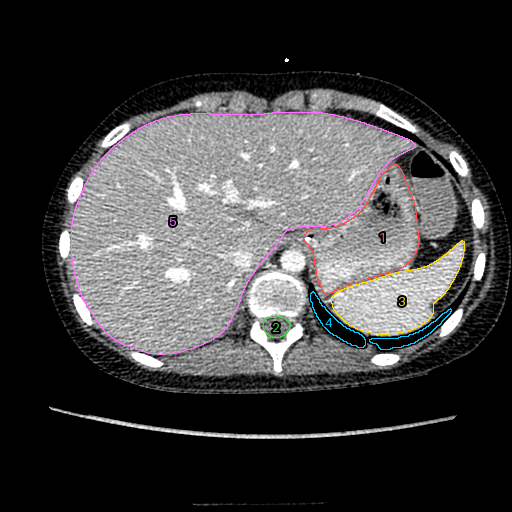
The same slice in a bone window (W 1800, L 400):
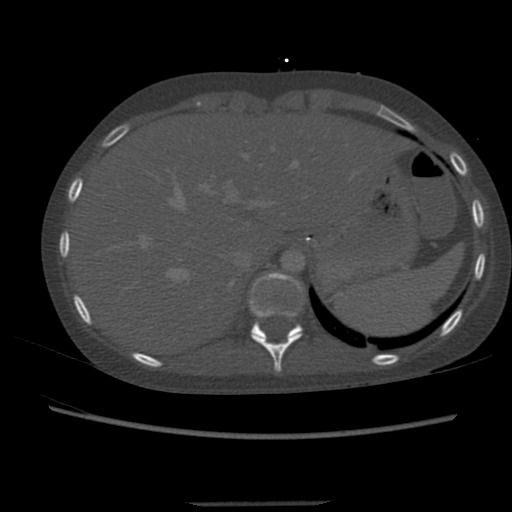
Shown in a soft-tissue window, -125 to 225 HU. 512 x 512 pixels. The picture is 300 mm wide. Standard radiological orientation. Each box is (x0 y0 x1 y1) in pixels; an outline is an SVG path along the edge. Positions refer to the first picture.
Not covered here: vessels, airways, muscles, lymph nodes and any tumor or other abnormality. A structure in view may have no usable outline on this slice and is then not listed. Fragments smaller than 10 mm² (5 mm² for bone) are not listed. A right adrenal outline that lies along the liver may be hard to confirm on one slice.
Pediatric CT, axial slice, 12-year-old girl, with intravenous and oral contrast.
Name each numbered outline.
1: stomach
2: spinal canal
3: spleen
4: left lung
5: liver
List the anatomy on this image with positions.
- Spinal canal: outline M275 316H281L288 320L290 323L287 332L280 337H272L268 335L264 331L262 326L263 320L265 318Z
- Left lung: outline M312 291L315 293L321 304L339 322L347 328L355 332H358L364 337L365 345L363 347H357L355 345H351L343 341L330 333L322 325L316 316L312 307V303L310 301V293Z; outline M450 308V313L439 325L430 333L414 343L404 345L401 347H393L390 349H380L375 343L369 341V339L371 338H397L400 336H407L409 334L417 332L434 321L442 313Z
- Liver: outline M272 112H322L343 116L407 138L415 147L392 159L381 170L359 207L345 219L326 226H298L287 230L250 277L227 327L213 339L191 349L158 354L135 349L112 338L84 302L71 257L74 209L94 167L123 138L161 118L190 113Z
- Spleen: outline M461 240L464 241V251L459 269L448 289L433 304L431 317L421 325L398 333H371L349 325L333 309L331 297L336 292L388 274L426 266Z
- Stomach: outline M393 164L401 169L415 205L419 238L415 254L399 269L325 294L316 276L312 251L303 235L311 229L339 225L356 215L381 175Z
- Large intestine: outline M420 150L428 152L441 165L450 180L455 195V220L451 231L443 237H428L421 229L420 210L409 179L410 160Z
- Bones: (60 233 69 255); (68 179 81 200); (74 296 90 322); (104 125 127 145); (134 353 158 366); outline M256 324L264 332L267 339L273 343L282 342L286 338L290 330L293 328L297 326L301 328L300 336L292 342L285 350L281 359V367L279 370H277L274 367V361L269 352L262 345L253 339L251 335V330L252 327Z; (252 301 272 317); (266 272 286 279); (374 354 396 365); outline M383 106L408 122L411 125V128L407 129L382 117L378 113V111Z; (442 311 461 334); (450 153 466 174); (472 201 483 226); (474 256 484 277)
- Skin surface: outline M288 70L349 72L400 86L430 106L475 153L485 167L510 222V295L493 328L472 351L428 373L341 389L294 393L240 392L232 395L176 393L136 385L99 369L78 348L62 323L52 301L42 263V227L46 209L68 161L117 106L153 84L204 72L282 73Z